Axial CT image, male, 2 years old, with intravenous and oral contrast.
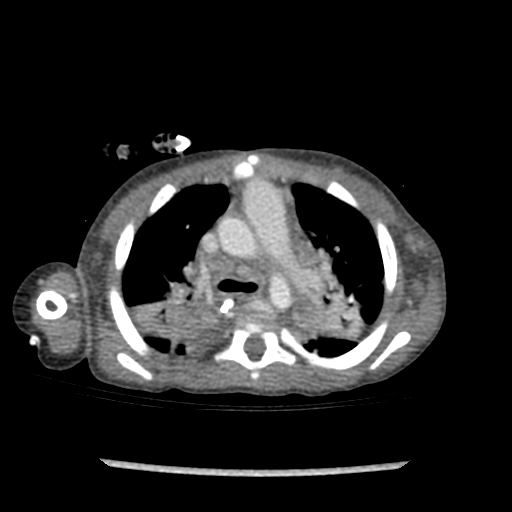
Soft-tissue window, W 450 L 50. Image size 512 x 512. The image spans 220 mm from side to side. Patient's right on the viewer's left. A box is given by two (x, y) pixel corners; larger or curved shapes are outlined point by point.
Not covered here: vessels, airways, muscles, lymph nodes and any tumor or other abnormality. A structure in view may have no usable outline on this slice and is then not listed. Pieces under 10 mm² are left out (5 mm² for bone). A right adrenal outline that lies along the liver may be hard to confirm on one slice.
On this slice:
Right lung: outline (219, 185) (227, 191) (227, 205) (197, 240) (193, 256) (181, 266) (178, 278) (171, 280) (163, 274) (167, 286) (156, 299) (128, 303) (124, 296) (124, 271) (136, 235) (145, 222) (184, 189); (147, 338)-(167, 350); about 12.4 cm² on this slice. The esophagus is at (220, 296)-(237, 313). Spinal canal: (243, 335)-(266, 356). The left lung is at outline (296, 184) (307, 184) (343, 202) (357, 211) (370, 226) (383, 266) (381, 305) (371, 322) (362, 315) (364, 305) (353, 290) (347, 291) (334, 270) (335, 258) (341, 248) (335, 245) (332, 254) (323, 245) (316, 245) (312, 240) (316, 234) (300, 223) (293, 192); (309, 339)-(353, 355); about 11.9 cm² on this slice. Skeleton: outline (50, 290) (59, 294) (65, 300) (67, 306) (64, 313) (58, 318) (54, 319) (46, 319) (42, 317) (38, 313) (36, 307) (36, 301) (40, 294) (42, 292); outline (112, 290) (115, 290) (117, 292) (133, 326) (145, 344) (146, 349) (142, 354) (131, 347) (120, 332) (114, 318) (110, 301) (110, 293); (115, 224)-(133, 268); (117, 353)-(151, 379); (150, 184)-(175, 211); outline (248, 324) (254, 324) (259, 327) (259, 331) (252, 331) (243, 343) (243, 351) (251, 362) (258, 362) (266, 350) (265, 340) (262, 335) (265, 332) (272, 332) (277, 338) (277, 344) (283, 350) (292, 355) (294, 357) (294, 361) (291, 364) (283, 361) (273, 361) (263, 367) (250, 369) (232, 359) (217, 359) (216, 356) (227, 350) (232, 344) (235, 331) (246, 331) (248, 329); (235, 156)-(257, 177); (251, 372)-(258, 378); outline (384, 323) (386, 326) (383, 334) (373, 350) (355, 365) (344, 369) (336, 369) (311, 363) (305, 356) (283, 341) (281, 337) (281, 332) (283, 329) (285, 329) (308, 353) (315, 354) (319, 358) (333, 359) (352, 350); (328, 182)-(356, 205); outline (402, 331) (405, 331) (410, 335) (409, 340) (402, 346) (392, 351) (379, 364) (372, 368) (372, 364) (383, 353) (394, 337); outline (379, 223) (383, 225) (386, 229) (391, 238) (395, 250) (397, 271) (395, 284) (391, 290) (389, 290) (386, 285) (384, 262) (378, 238) (377, 227). The outer skin contour is at outline (226, 148) (301, 148) (346, 158) (376, 176) (431, 237) (443, 262) (445, 311) (431, 342) (406, 367) (378, 383) (325, 395) (290, 393) (268, 396) (236, 392) (210, 396) (176, 388) (164, 393) (119, 389) (97, 379) (84, 360) (66, 369) (54, 369) (39, 357) (38, 339) (22, 330) (14, 315) (14, 300) (22, 283) (47, 264) (61, 262) (74, 265) (94, 219) (129, 176) (156, 162).